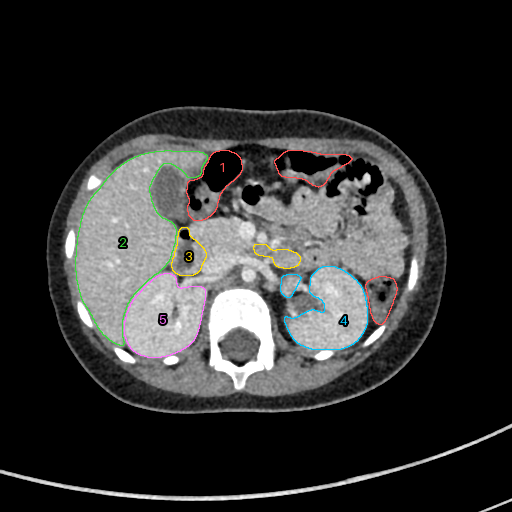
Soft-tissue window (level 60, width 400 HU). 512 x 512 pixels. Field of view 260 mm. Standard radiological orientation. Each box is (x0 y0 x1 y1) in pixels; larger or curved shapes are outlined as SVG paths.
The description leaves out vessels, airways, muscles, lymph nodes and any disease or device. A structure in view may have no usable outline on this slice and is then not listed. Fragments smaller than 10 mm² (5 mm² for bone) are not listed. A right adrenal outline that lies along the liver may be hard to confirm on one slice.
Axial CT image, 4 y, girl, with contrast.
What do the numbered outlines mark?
1: large intestine
2: liver
3: duodenum
4: left kidney
5: right kidney
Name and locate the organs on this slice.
- Spinal canal: outline M238 329L245 330L253 335L257 342V348L253 355L245 359L233 360L225 355L222 349V342L231 332Z
- Liver: outline M164 150L199 151L206 154L207 159L196 177H187L174 165L164 163L151 182V200L156 211L174 224L175 243L166 265L127 304L122 320L124 343L119 345L102 334L80 296L75 271L80 221L90 198L117 167L140 154Z
- Gallbladder: outline M165 165L175 168L186 179L184 194L187 201L185 203L186 219L184 221L161 214L152 197L151 186L158 173Z
- Pancreas: outline M217 218L240 220L237 226V235L248 243L247 251L244 254L234 252H218L213 255H209L206 247L192 235L191 226L193 224H199Z
- Duodenum: outline M181 227H187L189 229V234L204 248L206 252V257L200 270L193 275H179L175 273L171 267L172 258L177 244L178 231Z; outline M254 244H266L273 250H291L296 252L300 256V261L298 265L294 267H278L274 264L271 257L256 254L253 249Z
- Small intestine: outline M356 158H365L378 165L384 171L385 181L393 188V209L408 237L403 251L405 267L399 276L377 274L365 278L336 263L304 270L300 267V253L282 245L283 235L269 237L257 229L240 208V194L249 183H260L276 190L283 184H304L320 190L336 171Z with a hole M350 191L354 194L347 237L328 240L318 248L305 249L303 242L311 235L324 238L335 230L337 213Z
- Large intestine: outline M219 150H229L236 153L241 159L242 170L220 194L215 211L205 219L193 220L187 211L189 202L186 193L187 182L200 177L210 155Z; outline M287 150H303L321 154H346L352 159L348 163L334 170L326 182L318 187L304 179L285 177L278 173L274 160Z; outline M378 276H386L393 278L397 287L396 294L389 313L382 324L376 323L372 318L365 288V284L368 280Z
- Right kidney: outline M163 273L174 275L181 288L203 287L205 300L197 334L188 346L170 355L147 357L136 353L128 345L124 335V321L135 296L148 282Z
- Left kidney: (280 274 301 297); outline M322 266H335L350 274L361 285L365 295L366 327L357 341L341 349H311L300 345L292 338L284 322L285 316L293 318L311 309L321 312L324 310L322 301L309 292L310 277Z
- Skeleton: (65 231 75 257); (77 302 92 326); (87 176 100 189); (114 348 134 362); (164 355 178 364); outline M232 289L251 290L262 299L268 309L273 341L272 366L269 369L264 368L251 373L239 389L235 387L229 374L215 369L210 364L211 343L208 326L210 311L215 298Z with a hole M239 325L252 331L260 339L257 359L242 367L223 359L216 344L227 331Z; (315 350 332 359); (364 326 384 345); (408 259 417 289)
- Outer skin contour: outline M177 106L328 112L378 131L416 165L429 184L443 219L445 277L437 314L427 337L396 374L361 395L314 409L168 413L137 407L114 397L82 367L62 335L49 292L46 244L52 213L72 173L106 137L140 116Z